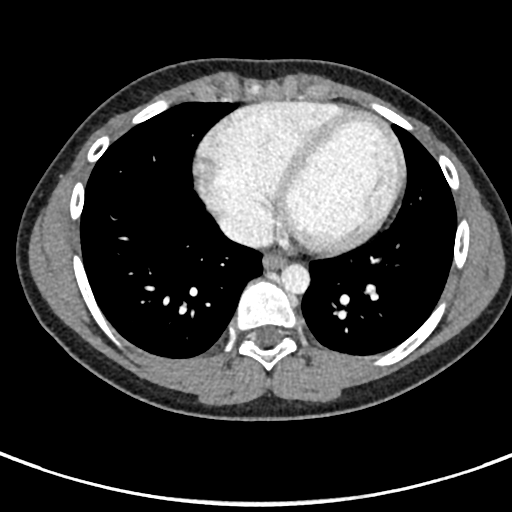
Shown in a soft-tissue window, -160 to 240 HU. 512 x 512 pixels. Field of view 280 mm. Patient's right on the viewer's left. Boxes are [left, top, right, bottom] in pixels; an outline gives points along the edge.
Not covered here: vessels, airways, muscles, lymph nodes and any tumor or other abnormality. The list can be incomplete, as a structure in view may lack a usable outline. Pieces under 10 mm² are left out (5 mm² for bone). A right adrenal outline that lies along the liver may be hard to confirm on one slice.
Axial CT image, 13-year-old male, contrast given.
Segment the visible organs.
| Label | Position |
|---|---|
| Vertebral canal | [254, 324, 281, 346] |
| Right lung | outline 187,102 219,102 233,106 217,118 197,142 191,156 191,189 205,213 228,240 260,254 261,271 245,283 227,324 205,350 188,357 171,357 133,343 106,316 96,300 84,265 80,224 90,175 104,153 139,124 with a hole 147,283 154,285 156,290 145,291 141,287 with a hole 191,285 198,289 194,298 187,293 with a hole 167,293 171,299 164,307 161,299 with a hole 183,299 189,308 196,311 192,320 188,311 182,316 177,314 177,307 |
| Left lung | outline 394,126 408,132 428,152 449,187 455,207 451,263 437,301 410,335 374,353 339,351 316,338 302,312 302,300 312,283 310,264 337,258 370,244 395,220 406,192 408,169 with a hole 370,255 381,256 382,260 372,265 369,263 with a hole 367,283 376,286 380,295 376,302 362,292 with a hole 342,293 350,296 348,315 344,320 331,313 331,303 338,306 |
| Heart | outline 274,100 358,106 387,123 401,147 405,182 399,205 384,227 355,247 328,257 312,257 280,248 251,247 225,234 195,187 192,171 195,152 205,135 235,110 |
| Esophagus | [263, 251, 289, 270] |
| Bone | [70, 183, 83, 218]; outline 75,256 78,257 81,262 95,303 115,341 103,330 96,321 82,295 73,267 73,260; [88, 137, 108, 161]; outline 159,101 163,101 166,104 166,107 164,109 143,121 136,123 133,121 134,117 138,113 148,106; [226, 328, 234, 350]; [238, 282, 295, 329]; outline 285,338 292,340 296,348 280,358 269,369 267,369 255,358 240,353 239,351 241,345 247,341 253,342 254,345 261,350 272,350 280,344; outline 373,104 383,106 391,110 403,118 411,126 411,128 407,129 389,120 379,113 372,106; outline 442,304 444,305 444,308 438,322 424,340 413,350 401,359 393,363 386,365 380,365 376,363 378,360 392,352 409,338; outline 441,156 446,157 453,164 456,170 458,177 458,185 456,188 453,188 449,184 444,175 439,162; [454, 221, 469, 267] |
| Body surface (skin) | outline 224,57 308,58 352,66 412,94 459,135 510,210 511,219 510,306 472,349 424,383 364,409 294,421 224,421 175,413 123,393 73,359 42,326 30,308 20,282 16,266 16,237 28,199 54,157 105,100 137,78 184,60 |